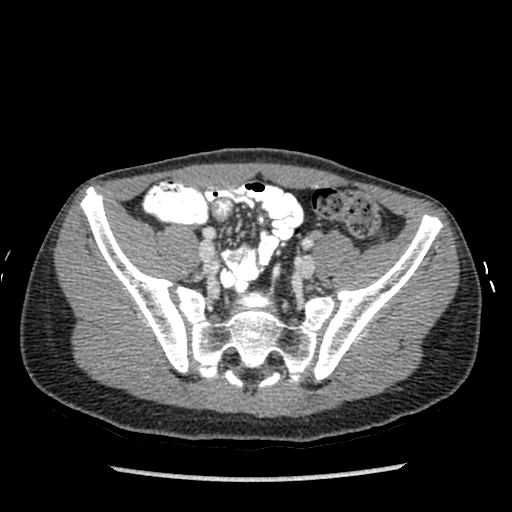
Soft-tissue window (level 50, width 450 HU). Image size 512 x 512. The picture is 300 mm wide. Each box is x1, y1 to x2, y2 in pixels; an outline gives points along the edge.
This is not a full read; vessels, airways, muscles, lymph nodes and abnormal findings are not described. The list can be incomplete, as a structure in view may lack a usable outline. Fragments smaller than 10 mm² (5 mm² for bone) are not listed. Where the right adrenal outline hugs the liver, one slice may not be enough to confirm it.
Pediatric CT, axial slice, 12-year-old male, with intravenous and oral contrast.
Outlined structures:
The large bowel is at outline [164, 178, 188, 182, 200, 188, 204, 194, 209, 214, 208, 220, 204, 225, 192, 226, 161, 223, 144, 210, 142, 206, 144, 194, 153, 184]; outline [319, 186, 361, 190, 370, 194, 379, 205, 383, 218, 379, 232, 370, 238, 358, 239, 348, 231, 341, 221, 317, 214, 310, 205, 310, 194, 314, 188]. Small bowel: outline [251, 180, 262, 181, 290, 192, 301, 205, 303, 220, 294, 229, 292, 236, 276, 246, 264, 270, 248, 283, 247, 289, 235, 292, 220, 282, 223, 266, 220, 253, 226, 249, 236, 249, 244, 242, 257, 247, 260, 243, 258, 217, 245, 201, 241, 201, 236, 204, 228, 219, 217, 221, 212, 216, 205, 191, 208, 188, 232, 189]. The bone is at outline [90, 187, 102, 197, 112, 235, 129, 261, 142, 273, 171, 282, 167, 288, 169, 298, 185, 328, 188, 361, 186, 371, 179, 371, 170, 362, 139, 306, 100, 251, 88, 218, 80, 205]; outline [179, 286, 202, 296, 205, 302, 204, 321, 229, 321, 240, 312, 253, 310, 269, 313, 291, 328, 301, 326, 306, 320, 305, 305, 310, 300, 329, 297, 334, 303, 329, 316, 315, 331, 313, 355, 303, 370, 295, 373, 299, 376, 296, 381, 291, 381, 293, 374, 279, 351, 272, 349, 260, 364, 250, 366, 232, 345, 221, 352, 216, 374, 206, 377, 199, 370, 201, 364, 193, 356, 193, 324, 179, 307, 181, 301, 176, 292]; x1=225 y1=371 x2=242 y2=386; outline [251, 293, 259, 294, 262, 297, 266, 298, 269, 303, 261, 307, 248, 307, 239, 302, 244, 296, 248, 296]; x1=260 y1=373 x2=279 y2=386; outline [424, 215, 436, 217, 442, 226, 419, 265, 372, 316, 356, 336, 359, 339, 350, 344, 332, 371, 317, 379, 314, 368, 324, 334, 340, 307, 338, 292, 367, 287, 383, 276, 405, 253]. Body surface (skin) at outline [227, 147, 281, 148, 322, 156, 422, 192, 450, 212, 465, 238, 482, 286, 477, 354, 469, 374, 453, 394, 428, 409, 380, 427, 318, 441, 288, 443, 189, 441, 133, 433, 74, 411, 37, 386, 20, 350, 22, 304, 36, 254, 69, 196, 82, 183, 104, 172].